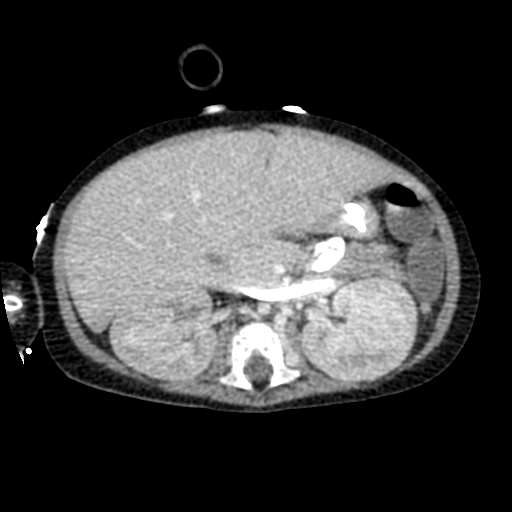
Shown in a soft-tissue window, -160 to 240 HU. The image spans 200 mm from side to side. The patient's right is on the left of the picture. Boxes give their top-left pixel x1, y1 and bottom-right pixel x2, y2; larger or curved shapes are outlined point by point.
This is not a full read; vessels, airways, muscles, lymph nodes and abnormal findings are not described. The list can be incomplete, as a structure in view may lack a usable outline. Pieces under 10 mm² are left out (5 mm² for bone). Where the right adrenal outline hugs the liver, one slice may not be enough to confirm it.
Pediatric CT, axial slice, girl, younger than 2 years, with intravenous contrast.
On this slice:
[{"structure": "spinal canal", "location": ["outline [252, 355, 264, 356, 271, 362, 272, 374, 269, 379, 257, 382, 248, 379, 244, 375, 243, 365, 246, 359]"]},
{"structure": "liver", "location": ["outline [243, 130, 275, 134, 291, 132, 332, 142, 388, 166, 403, 180, 372, 187, 305, 229, 263, 237, 232, 249, 228, 253, 226, 281, 218, 287, 206, 287, 186, 280, 158, 283, 128, 301, 101, 332, 92, 331, 73, 303, 63, 267, 68, 226, 85, 191, 107, 171, 142, 152]"], "area": "54.4 cm²"},
{"structure": "spleen", "location": ["x1=419 y1=300 x2=431 y2=315"]},
{"structure": "stomach", "location": ["outline [360, 196, 367, 196, 369, 198, 377, 215, 379, 225, 377, 233, 373, 238, 363, 240, 334, 233, 316, 233, 312, 231, 314, 227, 342, 206]"], "area": "2.8 cm²"},
{"structure": "pancreas", "location": ["outline [268, 240, 286, 240, 305, 248, 306, 259, 302, 270, 299, 273, 294, 274, 289, 272, 282, 263, 274, 262, 271, 265, 271, 268, 275, 274, 280, 276, 278, 281, 264, 281, 250, 275, 244, 265, 246, 251, 251, 246]", "x1=370 y1=259 x2=405 y2=281"], "area": "3.7 cm²"},
{"structure": "duodenum", "location": ["outline [237, 250, 243, 251, 242, 265, 245, 272, 259, 282, 278, 284, 325, 274, 335, 274, 341, 278, 342, 283, 335, 290, 304, 302, 276, 302, 246, 297, 232, 290, 228, 278, 229, 257, 233, 251]"], "area": "4.0 cm²"},
{"structure": "small intestine", "location": ["outline [311, 235, 333, 235, 359, 241, 392, 242, 399, 246, 400, 255, 370, 263, 368, 267, 377, 275, 365, 275, 346, 281, 334, 272, 302, 276, 308, 259, 307, 238]"], "area": "4.7 cm²"},
{"structure": "large intestine", "location": ["outline [392, 182, 403, 183, 415, 191, 426, 204, 435, 222, 443, 249, 444, 274, 441, 291, 434, 300, 420, 298, 413, 292, 408, 278, 407, 245, 397, 240, 387, 229, 384, 210, 374, 189]"], "area": "7.1 cm²"},
{"structure": "right kidney", "location": ["outline [173, 282, 193, 284, 209, 294, 212, 301, 210, 323, 216, 332, 215, 351, 209, 365, 200, 375, 185, 381, 157, 379, 132, 369, 117, 357, 109, 335, 112, 321, 131, 302, 152, 288]"], "area": "12.7 cm²"},
{"structure": "left kidney", "location": ["outline [369, 276, 397, 282, 411, 296, 417, 309, 413, 345, 397, 367, 379, 377, 366, 381, 334, 379, 305, 356, 301, 347, 302, 327, 309, 321, 320, 319, 344, 325, 346, 319, 333, 311, 331, 299, 348, 282]"], "area": "13.6 cm²"},
{"structure": "bones", "location": ["x1=5 y1=296 x2=21 y2=310", "outline [253, 323, 264, 324, 278, 335, 283, 343, 281, 346, 283, 364, 288, 370, 296, 370, 299, 373, 298, 375, 288, 381, 271, 385, 271, 378, 274, 372, 273, 366, 267, 357, 258, 349, 254, 348, 244, 361, 242, 367, 242, 372, 250, 385, 248, 389, 221, 380, 232, 372, 231, 350, 234, 336, 243, 328]"]},
{"structure": "skin surface", "location": ["outline [216, 104, 242, 108, 293, 107, 347, 122, 400, 150, 441, 187, 465, 224, 480, 277, 478, 305, 469, 335, 446, 368, 421, 385, 369, 400, 265, 413, 226, 412, 144, 401, 90, 387, 64, 373, 42, 350, 17, 337, 1, 309, 1, 305, 5, 305, 1, 266, 19, 262, 30, 253, 40, 222, 59, 194, 94, 158, 125, 136]"]}]